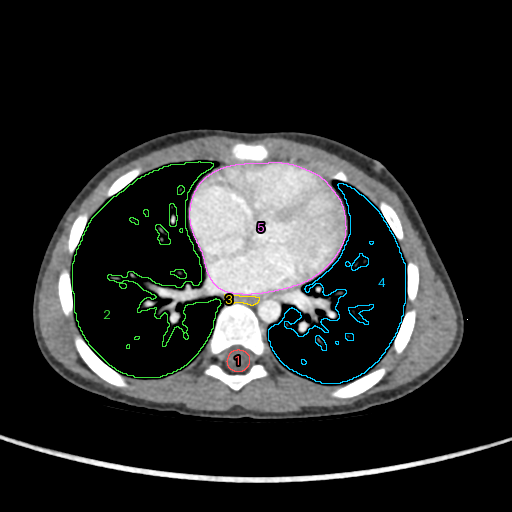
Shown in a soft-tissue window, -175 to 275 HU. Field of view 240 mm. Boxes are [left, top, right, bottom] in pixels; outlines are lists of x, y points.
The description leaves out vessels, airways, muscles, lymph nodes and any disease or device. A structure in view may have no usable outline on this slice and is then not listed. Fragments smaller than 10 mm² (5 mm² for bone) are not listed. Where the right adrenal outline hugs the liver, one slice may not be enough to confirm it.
Axial CT image, girl, 4 years old, with contrast.
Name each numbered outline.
1: spinal canal
2: right lung
3: esophagus
4: left lung
5: heart
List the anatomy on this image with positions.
Spinal canal: [226, 349, 249, 371]
Right lung: outline 198,161 213,163 193,183 185,201 185,227 201,266 199,284 186,281 181,287 161,285 132,271 126,277 110,274 107,277 117,282 133,281 156,296 145,298 137,311 156,307 154,315 157,318 164,312 167,314 169,326 163,336 163,346 174,327 186,331 182,321 187,304 219,299 221,303 215,313 213,328 198,353 180,369 160,377 127,375 109,365 88,344 78,326 72,291 74,255 91,218 113,196 153,170 170,164 with a hole 171,203 176,208 174,226 169,224 with a hole 157,224 168,233 168,244 159,242
Left lung: outline 338,183 346,184 363,195 379,211 393,234 405,263 405,303 397,332 377,362 347,381 321,383 289,369 279,360 270,346 268,329 277,324 291,307 300,312 301,317 291,324 285,321 284,325 299,336 314,325 327,332 321,319 336,320 339,317 335,306 338,298 346,292 344,289 328,295 323,294 319,283 308,292 304,289 338,259 350,233 348,206 with a hole 360,253 368,263 353,270 351,266 with a hole 370,304 373,305 370,309 358,313 367,324 358,321 348,309
Heart: outline 268,162 293,164 324,179 343,206 345,237 332,261 307,281 262,293 227,292 218,288 206,271 190,225 191,199 199,183 220,168
Esophagus: [224, 294, 259, 305]
Left nipple region: [373, 161, 382, 172]
Bones: [58, 272, 72, 314]; [68, 215, 86, 251]; outline 78,338 103,363 119,375 124,385 119,386 106,381 100,377 86,363 76,346 76,340; [108, 170, 139, 195]; outline 212,365 217,366 225,374 232,376 245,375 250,371 253,366 260,365 266,374 261,377 257,377 250,380 236,390 220,379 206,373 206,371; [211, 304, 263, 354]; [233, 144, 267, 160]; outline 380,369 384,370 383,375 371,387 361,393 351,397 338,397 333,394 339,389; [380, 203, 403, 238]; outline 412,311 415,313 415,318 411,335 405,347 400,352 398,352 395,348 396,337 400,330 404,317 408,312; [408, 263, 418, 299]
Skin surface: outline 198,129 307,133 344,144 381,164 413,203 457,296 462,334 449,361 425,383 392,401 347,417 291,422 208,421 138,407 92,393 58,373 39,347 33,306 40,266 60,220 85,185 121,154 160,136